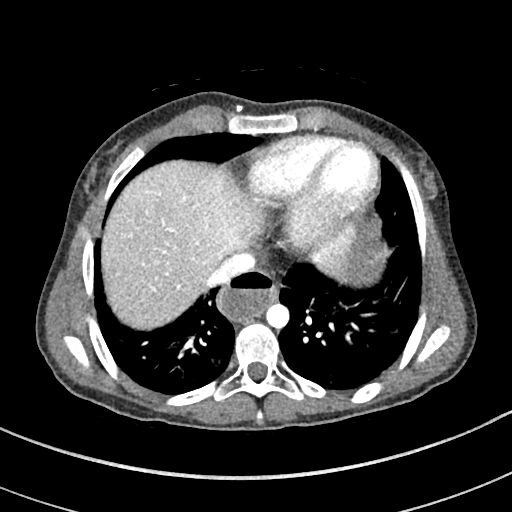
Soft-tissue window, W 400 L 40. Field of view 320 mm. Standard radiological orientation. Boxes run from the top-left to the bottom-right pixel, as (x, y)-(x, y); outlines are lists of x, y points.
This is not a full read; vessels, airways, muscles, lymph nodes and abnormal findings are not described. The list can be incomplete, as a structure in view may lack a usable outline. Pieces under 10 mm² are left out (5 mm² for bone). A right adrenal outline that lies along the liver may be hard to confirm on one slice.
Axial CT image, 9 y, female, contrast given.
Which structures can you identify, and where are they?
- Right breast: outline (119, 140) (122, 141) (121, 145) (114, 160) (101, 179) (97, 194) (88, 205) (81, 206) (79, 202) (80, 194) (94, 158) (108, 151)
- Right lung: outline (96, 252) (101, 293) (119, 326) (134, 332) (153, 332) (171, 326) (190, 309) (197, 312) (198, 301) (202, 302) (203, 308) (215, 307) (233, 329) (233, 346) (223, 369) (220, 367) (221, 355) (203, 355) (218, 373) (216, 377) (200, 387) (180, 393) (164, 393) (139, 383) (116, 362) (102, 334) (98, 320) (101, 312) (94, 302) with a hole (195, 332) (208, 343) (200, 349) (200, 358) (187, 353) (177, 360) (175, 350) (164, 348) (175, 339) (183, 340) with a hole (177, 363) (184, 370) (186, 389) (179, 384) (179, 370) (168, 373); outline (205, 134) (249, 136) (254, 139) (254, 143) (248, 149) (235, 153) (230, 157) (224, 157) (220, 161) (191, 157) (162, 159) (144, 167) (127, 180) (131, 170) (157, 146) (175, 138) (190, 138)
- Liver: outline (168, 161) (202, 162) (225, 168) (239, 180) (262, 211) (265, 224) (259, 240) (227, 256) (209, 276) (205, 284) (207, 289) (173, 319) (156, 327) (139, 328) (124, 323) (108, 299) (102, 267) (104, 231) (112, 208) (126, 186) (145, 170); outline (350, 222) (354, 227) (355, 238) (347, 254) (345, 275) (342, 278) (337, 278) (320, 270) (312, 261) (311, 254) (339, 233)
- Esophagus: (217, 270)-(277, 321)
- Spinal canal: (248, 362)-(267, 380)
- Heart: outline (299, 135) (355, 140) (371, 151) (377, 165) (377, 184) (370, 201) (328, 239) (301, 254) (291, 249) (286, 237) (288, 211) (256, 195) (248, 181) (252, 159) (261, 149) (278, 140)
- Left lung: outline (383, 160) (399, 175) (413, 213) (421, 275) (417, 317) (403, 348) (374, 377) (352, 387) (343, 387) (329, 379) (324, 386) (297, 373) (284, 358) (278, 337) (288, 325) (292, 312) (280, 300) (280, 292) (283, 288) (292, 289) (284, 279) (298, 267) (313, 268) (350, 296) (382, 285) (391, 259) (400, 247) (385, 235) (385, 223) (376, 208) (382, 189) with a hole (406, 276) (404, 287) (392, 304) (391, 300) with a hole (386, 285) (390, 286) (386, 293) (390, 297) (372, 306) (369, 300) (379, 297) with a hole (329, 289) (350, 303) (364, 295) (366, 297) (355, 308) (347, 312) (341, 310) (332, 316) (334, 299) (327, 296) (326, 300) (323, 293) with a hole (313, 296) (316, 301) (312, 306) (318, 311) (311, 313) (310, 326) (300, 326) (305, 308) with a hole (375, 310) (382, 313) (373, 319) (385, 330) (380, 328) (376, 334) (367, 334) (365, 330) (373, 326) (368, 318) (357, 315) (362, 311) with a hole (330, 320) (336, 326) (334, 334) (327, 326) with a hole (350, 320) (361, 331) (352, 337) (354, 344) (347, 346) (339, 329) (345, 330) (344, 323) with a hole (394, 327) (400, 330) (398, 334) (387, 331) with a hole (318, 329) (324, 333) (328, 344) (325, 347) (313, 335) with a hole (303, 335) (310, 337) (306, 344) (301, 341)
- Stomach: (345, 217)-(384, 288)
- Left breast: outline (407, 147) (419, 150) (428, 157) (433, 168) (437, 185) (437, 191) (433, 199) (428, 199) (426, 197) (418, 171) (404, 153) (404, 149)
- Bones: outline (66, 336) (76, 338) (80, 342) (87, 358) (88, 364) (86, 366) (79, 361) (71, 352) (65, 340); (82, 240)-(93, 294); outline (89, 319) (93, 320) (97, 325) (115, 364) (116, 376) (114, 378) (104, 367) (94, 349) (90, 337); outline (136, 148) (139, 148) (143, 152) (142, 156) (122, 177) (108, 197) (105, 198) (106, 191) (112, 175) (122, 162); outline (252, 324) (265, 325) (273, 334) (278, 348) (275, 365) (278, 371) (290, 380) (303, 395) (302, 399) (289, 397) (277, 390) (271, 390) (260, 396) (240, 390) (219, 400) (216, 400) (212, 394) (190, 404) (168, 403) (177, 395) (196, 390) (212, 382) (214, 382) (215, 391) (231, 377) (240, 366) (236, 352) (237, 338) (244, 328) with a hole (256, 360) (268, 367) (266, 378) (259, 384) (253, 382) (247, 375) (247, 365); (230, 115)-(296, 133); outline (282, 363) (284, 363) (298, 376) (320, 386) (325, 393) (321, 397) (314, 397) (306, 394) (296, 378) (284, 369); (352, 383)-(380, 403); outline (423, 314) (425, 315) (425, 323) (420, 340) (408, 362) (403, 367) (400, 368) (400, 364) (408, 340) (416, 324); outline (402, 167) (411, 176) (423, 208) (423, 214) (425, 218) (425, 243) (423, 253) (420, 244) (420, 235) (418, 232) (416, 216) (404, 180); outline (444, 326) (449, 329) (446, 339) (426, 358) (420, 361) (418, 357) (425, 347) (429, 338) (436, 330) (439, 328) (442, 329)
- Skin surface: outline (209, 91) (261, 102) (317, 99) (347, 104) (397, 126) (428, 154) (445, 186) (453, 240) (477, 318) (471, 352) (453, 377) (423, 396) (397, 407) (334, 423) (264, 433) (218, 433) (137, 421) (77, 397) (57, 379) (38, 346) (36, 314) (62, 235) (70, 198) (82, 170) (100, 146) (134, 118) (176, 98)